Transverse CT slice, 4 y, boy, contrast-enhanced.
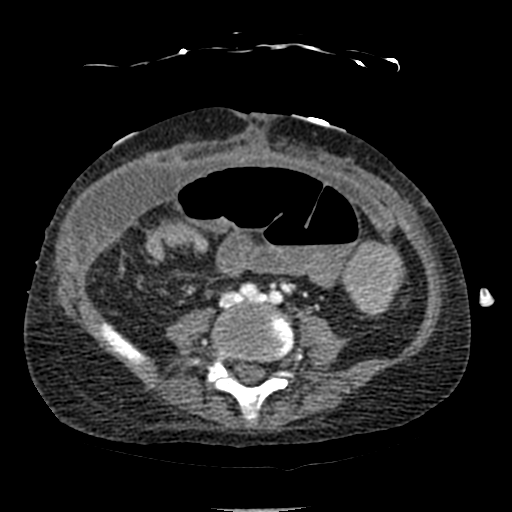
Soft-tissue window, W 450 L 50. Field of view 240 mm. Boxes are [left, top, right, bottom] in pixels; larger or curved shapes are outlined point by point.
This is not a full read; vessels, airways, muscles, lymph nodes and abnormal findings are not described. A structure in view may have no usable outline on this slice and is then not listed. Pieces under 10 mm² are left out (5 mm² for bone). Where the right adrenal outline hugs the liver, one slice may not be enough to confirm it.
Outlined structures:
Small bowel at outline 256,163 279,164 311,172 336,185 352,200 360,221 360,234 333,287 323,288 297,275 252,270 228,278 218,269 215,257 225,235 195,225 180,213 175,197 179,188 188,181 219,168. Large bowel: outline 174,223 186,225 203,234 209,240 207,249 204,252 198,252 189,246 167,247 165,255 160,261 158,262 152,260 148,257 145,251 146,237 156,228; outline 365,241 377,242 392,248 399,256 404,272 401,285 391,302 385,309 373,315 367,314 357,305 343,284 344,271 352,255. Bone: outline 105,326 108,326 113,332 138,352 140,356 137,359 134,359 117,351 104,335; outline 216,364 220,364 231,379 246,388 260,386 272,378 284,379 286,380 287,384 284,387 276,389 269,393 263,399 259,406 257,406 258,402 256,400 251,404 250,409 245,410 230,392 219,389 215,383 209,379 208,375 210,369; [247, 412, 255, 418]; [273, 319, 292, 353]. Body surface (skin): outline 212,107 308,116 329,122 378,150 424,194 455,246 467,281 471,319 465,369 457,385 442,401 415,419 390,429 315,443 255,447 118,443 79,431 53,411 29,371 23,346 23,326 37,259 56,208 76,178 123,137 173,116.